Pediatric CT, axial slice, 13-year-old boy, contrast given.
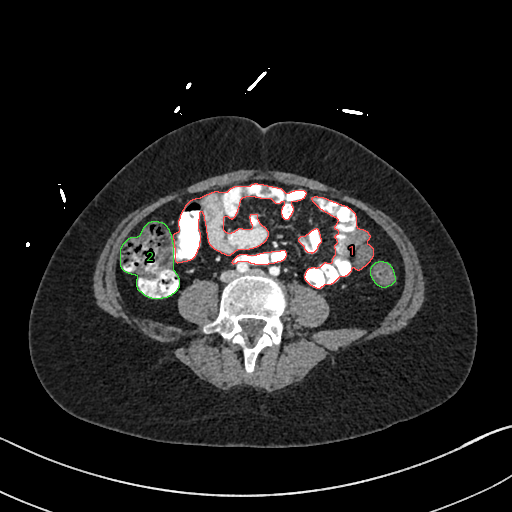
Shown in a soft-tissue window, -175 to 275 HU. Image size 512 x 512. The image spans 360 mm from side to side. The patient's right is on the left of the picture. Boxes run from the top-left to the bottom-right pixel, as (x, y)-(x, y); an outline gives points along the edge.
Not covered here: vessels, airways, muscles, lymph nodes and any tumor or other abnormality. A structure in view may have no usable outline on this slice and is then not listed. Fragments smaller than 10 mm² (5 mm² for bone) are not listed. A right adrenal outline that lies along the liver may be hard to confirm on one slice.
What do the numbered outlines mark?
1: small intestine
2: large intestine
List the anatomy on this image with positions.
- Small intestine: outline (254, 183) (281, 188) (286, 193) (304, 190) (306, 194) (304, 198) (291, 202) (293, 211) (288, 219) (284, 219) (281, 214) (283, 201) (275, 203) (270, 198) (243, 197) (235, 216) (232, 219) (227, 216) (223, 218) (223, 229) (228, 233) (238, 228) (250, 229) (252, 225) (249, 216) (257, 214) (259, 222) (268, 231) (268, 236) (260, 245) (238, 249) (230, 255) (221, 253) (209, 244) (201, 211) (197, 252) (192, 259) (177, 263) (173, 234) (179, 230) (178, 220) (185, 205) (192, 199) (214, 191) (226, 192) (234, 186) (249, 186); outline (280, 250) (285, 250) (286, 256) (283, 260) (274, 263) (254, 264) (247, 261) (238, 261) (233, 264) (231, 262) (239, 254) (255, 255) (263, 252); outline (315, 228) (317, 228) (319, 231) (321, 242) (318, 245) (317, 249) (311, 253) (307, 252) (304, 249) (304, 247) (298, 241) (298, 238) (300, 236) (304, 236); outline (314, 196) (326, 198) (350, 208) (355, 213) (357, 227) (367, 231) (370, 235) (367, 243) (373, 248) (373, 256) (365, 266) (359, 270) (353, 267) (347, 275) (340, 276) (333, 283) (325, 284) (320, 288) (310, 285) (305, 280) (304, 275) (308, 268) (316, 268) (324, 262) (330, 263) (332, 261) (335, 254) (334, 245) (337, 242) (334, 236) (338, 233) (334, 226) (338, 220) (320, 209) (311, 199)
- Large intestine: outline (151, 221) (162, 222) (169, 229) (173, 243) (173, 269) (179, 278) (177, 290) (162, 298) (151, 298) (144, 295) (137, 289) (137, 276) (124, 271) (120, 266) (122, 244) (128, 238) (138, 236) (143, 227); outline (378, 261) (387, 262) (392, 267) (395, 276) (395, 281) (391, 285) (381, 287) (377, 285) (372, 279) (370, 275) (370, 268) (375, 262)
- Bones: outline (243, 276) (261, 276) (272, 280) (281, 290) (285, 303) (279, 316) (282, 327) (279, 342) (263, 347) (255, 358) (252, 371) (249, 372) (246, 370) (244, 349) (245, 347) (253, 348) (265, 332) (263, 329) (266, 322) (263, 319) (247, 317) (238, 321) (241, 328) (238, 333) (243, 338) (243, 344) (234, 342) (232, 337) (228, 339) (216, 331) (205, 332) (219, 315) (225, 288)
- Skin surface: outline (218, 116) (236, 116) (263, 125) (305, 122) (340, 132) (397, 170) (428, 203) (463, 262) (477, 320) (475, 352) (469, 372) (460, 387) (441, 406) (373, 435) (333, 445) (218, 447) (157, 443) (106, 431) (74, 417) (49, 395) (32, 363) (28, 326) (36, 292) (60, 241) (93, 198) (142, 150) (181, 126)